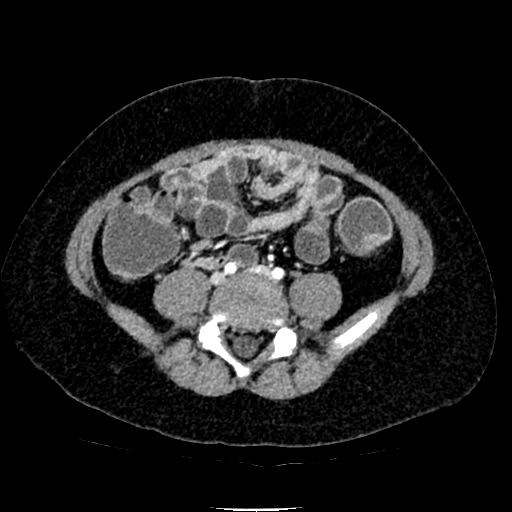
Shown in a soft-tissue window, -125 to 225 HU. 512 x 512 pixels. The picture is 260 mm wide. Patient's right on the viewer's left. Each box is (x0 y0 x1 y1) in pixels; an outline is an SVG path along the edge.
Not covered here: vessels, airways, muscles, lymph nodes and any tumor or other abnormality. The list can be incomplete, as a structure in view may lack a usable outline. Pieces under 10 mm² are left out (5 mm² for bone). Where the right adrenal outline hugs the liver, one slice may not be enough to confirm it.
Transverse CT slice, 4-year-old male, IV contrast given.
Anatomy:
- Small bowel: outline M246 144L269 146L301 156L323 174L341 180L343 200L330 217V252L326 261L309 263L295 252L294 238L298 229L308 221L309 211L284 229L241 236L225 233L211 238L197 235L193 219L177 213L174 193L160 184L162 175Z; outline M240 243L248 244L255 248L257 252V260L255 263L241 267L228 260L220 267L214 269H206L195 264V261L199 257H211L219 254L224 255L232 246Z
- Large bowel: outline M138 186H147L151 194L161 190L170 193L174 203L172 223L180 247L177 253L150 273L133 281H119L104 262L103 228L111 207Z; outline M358 196L369 197L378 201L389 213L392 223L390 238L368 257L351 253L341 241L335 228V221L342 207Z
- Bone: outline M219 314L225 317L223 320L218 321L216 323L219 330L218 337L220 339V344L235 361L248 369V373L245 375L239 376L231 363L211 349L205 348L199 339L200 329L209 322L215 315Z; (271 327 295 357); outline M371 312H375L377 316L376 318L358 337L342 347L335 342L336 338Z
- Body surface (skin): outline M216 76L303 78L343 88L395 119L434 162L475 229L488 263L496 299L497 324L493 347L479 379L465 397L428 415L338 444L317 447L197 444L130 425L80 403L24 356L1 299V258L44 184L94 128L126 104L166 86Z